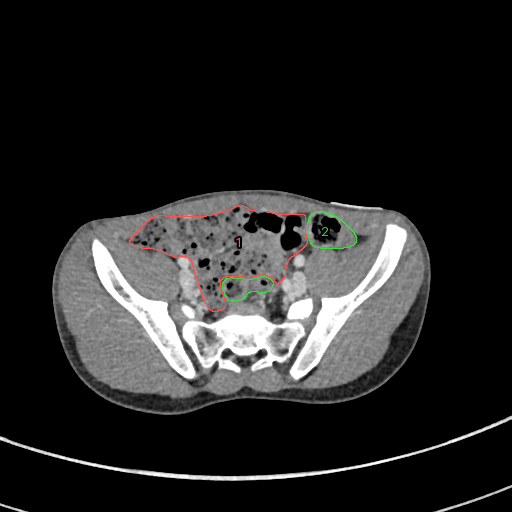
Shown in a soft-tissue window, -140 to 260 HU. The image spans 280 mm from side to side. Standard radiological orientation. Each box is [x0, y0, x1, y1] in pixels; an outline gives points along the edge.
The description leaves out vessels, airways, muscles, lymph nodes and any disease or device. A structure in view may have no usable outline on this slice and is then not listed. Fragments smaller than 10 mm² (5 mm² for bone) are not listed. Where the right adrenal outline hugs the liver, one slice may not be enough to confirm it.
Axial CT, boy, 8 years old, contrast given.
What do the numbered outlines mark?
1: small bowel
2: large bowel
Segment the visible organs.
Small bowel: outline 238,205 277,214 304,214 307,243 288,260 285,275 278,284 261,274 224,277 220,287 225,307 221,310 212,311 207,307 187,257 174,257 129,243 133,234 156,215 205,216
Large bowel: [222, 276, 273, 301]; [307, 211, 356, 248]
Bone: outline 95,242 105,247 124,279 136,292 166,304 178,332 188,320 185,307 192,310 196,321 206,324 235,314 260,316 280,325 294,303 308,299 311,311 303,335 284,359 260,368 255,364 266,355 264,349 247,355 224,349 221,358 236,367 229,369 218,362 203,365 184,341 183,349 193,367 193,375 186,377 171,366 138,319 103,285 92,253; outline 391,224 400,227 405,232 403,246 391,274 348,316 317,363 303,375 294,377 291,373 292,367 316,323 322,301 325,298 344,296 362,282 373,266 384,242 386,228
Body surface (skin): outline 224,190 279,190 328,203 386,208 402,214 418,230 427,249 431,271 425,316 409,356 382,385 340,403 316,405 244,398 177,415 156,415 107,401 76,374 62,347 52,304 54,270 70,237 94,220 135,214 182,198